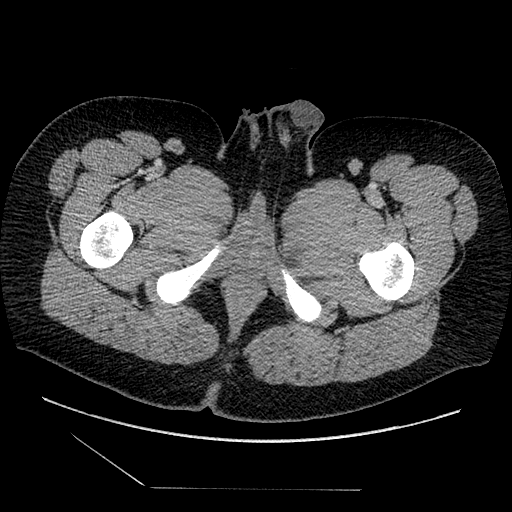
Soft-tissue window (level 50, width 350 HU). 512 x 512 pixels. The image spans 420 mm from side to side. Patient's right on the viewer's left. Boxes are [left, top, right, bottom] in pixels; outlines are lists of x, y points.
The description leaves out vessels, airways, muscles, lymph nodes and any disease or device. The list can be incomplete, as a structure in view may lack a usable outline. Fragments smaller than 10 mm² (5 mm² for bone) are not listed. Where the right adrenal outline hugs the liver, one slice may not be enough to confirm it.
Pediatric CT, axial slice, 15-year-old boy, with intravenous and oral contrast.
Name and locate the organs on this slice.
Gonad (testis): [290, 102, 319, 127]
Right proximal femur: [80, 213, 133, 267]
Left proximal femur: [359, 242, 414, 299]
Other bones: outline 216,247 218,250 217,254 208,267 192,284 188,291 189,292 184,298 175,303 169,303 164,301 160,297 156,287 158,279 161,276 192,266 199,262; outline 285,273 288,274 303,290 312,296 319,304 321,309 317,317 308,321 302,319 295,312 286,292 286,281 284,278
Skin surface: outline 107,96 149,96 186,102 205,111 226,134 245,112 304,100 313,104 330,124 362,116 401,116 441,122 470,136 484,148 495,167 510,221 510,290 489,357 480,365 458,369 409,393 352,413 295,423 249,423 226,419 205,410 180,411 147,405 83,379 21,348 8,318 0,271 1,220 16,167 34,138 54,118 78,104